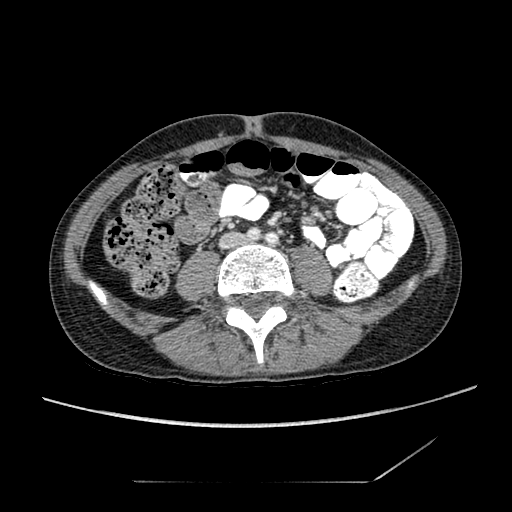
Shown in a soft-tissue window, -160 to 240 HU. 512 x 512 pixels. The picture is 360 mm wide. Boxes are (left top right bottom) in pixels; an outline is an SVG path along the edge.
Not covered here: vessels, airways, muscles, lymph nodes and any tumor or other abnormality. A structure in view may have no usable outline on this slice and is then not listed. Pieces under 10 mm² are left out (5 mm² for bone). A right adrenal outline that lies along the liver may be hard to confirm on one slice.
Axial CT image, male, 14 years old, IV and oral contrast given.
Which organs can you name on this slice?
Large intestine and small intestine.
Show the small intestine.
Outline M243 138L339 158L372 174L404 202L413 216V236L405 252L381 278L361 259L332 267L325 254L304 237L301 225H318L333 244L341 243L352 226L336 217L334 200L316 194L309 184L301 185L269 170L249 177L222 172L217 177L221 186L225 188L232 183L250 186L266 197L269 202L267 209L254 221L236 216L221 217L212 224L203 239L192 245L184 244L174 230L186 191L179 163L189 156L224 148Z.
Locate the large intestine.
Outline M163 162L177 166L184 188L177 213L168 224L180 245L181 259L168 274L166 290L156 297L147 298L136 293L126 274L105 257L102 235L107 222L120 213L127 199L136 194L143 175Z; (333 262 378 302).
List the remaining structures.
- Bones: (90 283 106 303); outline M243 246H264L278 252L287 264L293 288L292 292L286 295L279 290H262L221 295L218 291L220 267L230 253Z; outline M278 306L283 309L286 314V318L283 321L277 323L265 336L262 350L263 360L260 363L258 362L256 357V351L251 338L241 328L230 325L226 321V316L230 308H238L242 309L257 323L271 307Z
- Skin surface: outline M274 112L310 114L353 130L411 171L441 201L455 227L461 252L459 293L441 332L421 352L394 365L362 373L297 381L194 383L180 379H155L108 369L89 359L64 331L50 293V250L58 224L69 205L107 166L161 128L209 114L254 116Z